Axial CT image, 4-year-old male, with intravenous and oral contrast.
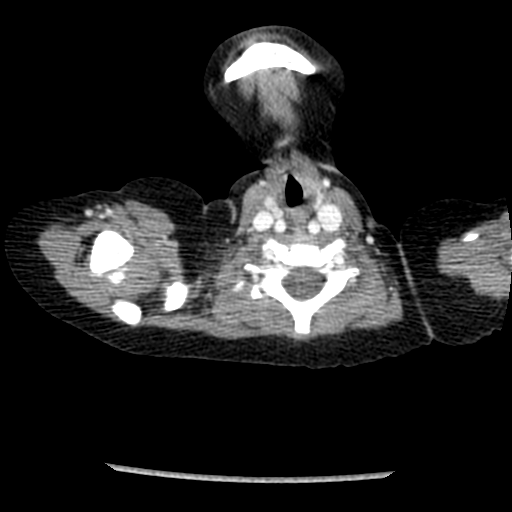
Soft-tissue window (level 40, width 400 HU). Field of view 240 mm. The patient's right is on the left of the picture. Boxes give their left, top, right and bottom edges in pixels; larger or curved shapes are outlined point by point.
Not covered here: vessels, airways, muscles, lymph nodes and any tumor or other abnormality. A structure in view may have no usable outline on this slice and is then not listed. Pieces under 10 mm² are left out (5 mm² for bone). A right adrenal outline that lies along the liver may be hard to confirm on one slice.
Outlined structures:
Spinal canal: left=286, top=269, right=322, bottom=299. Bones at left=90, top=230, right=133, bottom=275; left=108, top=271, right=124, bottom=283; left=112, top=301, right=140, bottom=323; left=165, top=282, right=187, bottom=310; outline (261, 42) (281, 44) (296, 51) (315, 68) (314, 71) (311, 73) (302, 73) (294, 69) (289, 70) (283, 66) (275, 66) (256, 70) (245, 76) (226, 81) (226, 70) (240, 58) (250, 46); left=235, top=282, right=243, bottom=289; outline (270, 239) (288, 248) (293, 244) (308, 244) (320, 250) (340, 239) (344, 244) (341, 249) (343, 261) (340, 264) (334, 262) (330, 269) (358, 270) (339, 292) (312, 314) (307, 333) (297, 332) (291, 312) (261, 287) (258, 288) (261, 297) (253, 298) (251, 295) (254, 285) (251, 280) (252, 274) (245, 266) (247, 264) (258, 267) (276, 266) (277, 263) (266, 257) (263, 249) with a hole (278, 261) (290, 266) (319, 267) (325, 264) (320, 270) (327, 274) (327, 281) (313, 298) (297, 301) (281, 286) (280, 281) (287, 273) (287, 269) (278, 264). Skin surface: outline (260, 26) (286, 26) (299, 30) (319, 42) (338, 62) (344, 88) (334, 125) (335, 157) (380, 220) (395, 225) (426, 204) (452, 198) (496, 202) (510, 211) (510, 302) (497, 327) (487, 336) (464, 345) (430, 345) (397, 357) (345, 367) (306, 368) (153, 357) (112, 347) (56, 318) (39, 306) (19, 284) (1, 250) (1, 235) (12, 217) (34, 202) (107, 190) (145, 177) (173, 179) (206, 196) (217, 196) (246, 171) (248, 155) (208, 101) (203, 80) (212, 54) (224, 41).